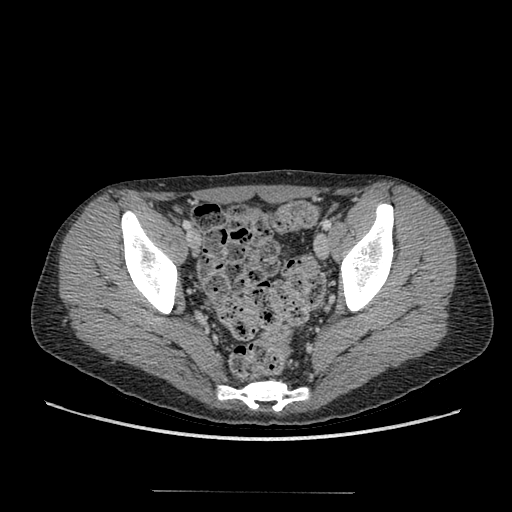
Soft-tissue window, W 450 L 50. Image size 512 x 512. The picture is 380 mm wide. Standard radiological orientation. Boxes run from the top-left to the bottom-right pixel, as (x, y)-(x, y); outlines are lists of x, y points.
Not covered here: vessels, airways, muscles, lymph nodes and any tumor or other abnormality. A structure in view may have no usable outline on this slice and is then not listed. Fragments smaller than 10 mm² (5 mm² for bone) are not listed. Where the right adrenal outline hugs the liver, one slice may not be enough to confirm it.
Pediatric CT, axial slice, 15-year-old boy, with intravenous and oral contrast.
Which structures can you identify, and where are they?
| Label | Position |
|---|---|
| Small bowel | outline (203, 203) (216, 203) (225, 209) (244, 203) (267, 210) (267, 224) (274, 238) (282, 243) (279, 254) (281, 265) (277, 273) (265, 275) (228, 292) (215, 302) (211, 301) (202, 290) (197, 276) (203, 235) (189, 214) (193, 206); area 35.8 cm² |
| Large bowel | outline (304, 254) (310, 256) (321, 269) (326, 292) (323, 301) (310, 311) (309, 318) (293, 327) (289, 354) (264, 339) (237, 340) (217, 322) (216, 307) (227, 296) (266, 278) (272, 282) (280, 280) (283, 267) (295, 256); outline (292, 200) (307, 200) (314, 205) (319, 206) (321, 208) (320, 217) (311, 227) (293, 229) (283, 233) (277, 233) (270, 223) (269, 215) (277, 207); area 41.0 cm² |
| Rectum | outline (254, 341) (268, 344) (286, 355) (286, 364) (281, 375) (276, 377) (255, 377) (246, 380) (239, 380) (234, 376) (228, 365) (228, 354) (230, 350) (234, 346); area 10.3 cm² |
| Bone | outline (128, 211) (135, 215) (145, 234) (176, 267) (177, 281) (174, 303) (168, 313) (161, 312) (148, 301) (134, 285) (128, 271) (121, 228) (122, 217); outline (262, 381) (280, 382) (285, 384) (287, 390) (290, 392) (304, 387) (308, 392) (307, 397) (302, 400) (289, 402) (279, 411) (274, 410) (272, 407) (277, 403) (275, 399) (255, 399) (254, 402) (258, 406) (254, 409) (238, 398) (219, 399) (218, 397) (220, 389) (219, 386) (228, 386) (236, 390) (241, 390) (253, 382); outline (384, 203) (393, 209) (391, 234) (393, 254) (389, 272) (377, 293) (363, 307) (352, 311) (347, 306) (343, 293) (341, 263) (348, 252) (369, 231) (375, 221) (377, 207) |
| Body surface (skin) | outline (263, 170) (381, 174) (410, 182) (441, 201) (460, 224) (489, 296) (493, 324) (483, 351) (450, 373) (374, 409) (309, 427) (267, 428) (220, 425) (157, 407) (82, 373) (40, 346) (31, 321) (36, 286) (54, 236) (70, 214) (90, 196) (106, 186) (128, 180) (258, 173) |